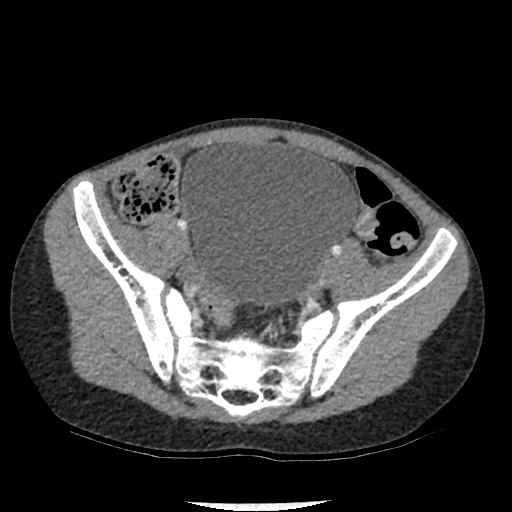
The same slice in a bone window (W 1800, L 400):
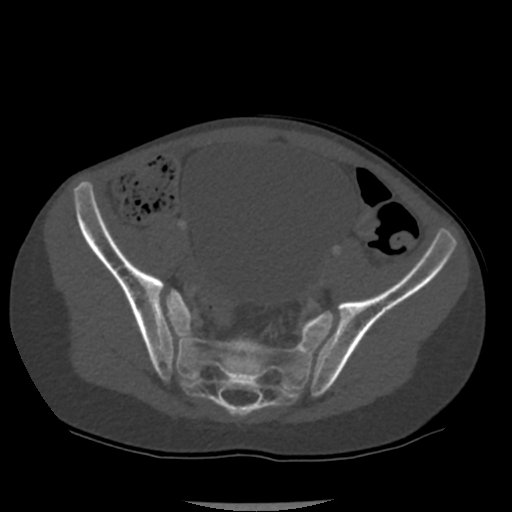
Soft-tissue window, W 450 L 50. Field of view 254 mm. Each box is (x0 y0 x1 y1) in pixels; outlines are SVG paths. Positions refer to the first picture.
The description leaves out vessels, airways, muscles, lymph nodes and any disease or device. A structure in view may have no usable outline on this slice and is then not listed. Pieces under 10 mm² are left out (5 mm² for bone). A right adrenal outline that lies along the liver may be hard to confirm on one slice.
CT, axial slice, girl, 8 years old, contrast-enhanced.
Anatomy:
- Large bowel: outline M160 152H170L180 162L178 212L148 225L124 221L112 203L110 179L115 173Z; outline M201 283H203L216 294L235 300L240 303L241 305L233 325L230 327H221L215 325L203 314L200 309L198 299V292Z; outline M355 165L366 167L379 176L417 217L422 231L421 238L404 257L396 260L381 259L370 252L354 233L353 227L361 209L353 176Z
- Bladder: outline M248 141L288 144L335 164L350 180L357 200V214L349 231L327 253L313 286L297 299L282 305H259L213 290L198 268L190 227L181 207L182 171L192 154L209 146Z
- Bone: outline M82 181L92 185L101 216L122 253L136 267L159 278L164 284L160 292V305L173 338L172 367L167 381L152 365L122 289L81 234L73 189Z; outline M171 289L180 294L194 316L189 323L192 337L207 342L248 339L274 352L281 348H294L302 338L301 327L329 311L333 315L332 325L312 353L308 379L294 402L287 407L266 406L242 416L232 415L206 397L188 395L182 388L183 378L176 368L179 338L166 315V296Z with a hole M197 364L217 365L225 374L224 379L214 380V395L192 390L203 380L199 377Z with a hole M271 370L278 371L282 381L276 387L264 388L258 377L263 371Z with a hole M225 387L251 388L257 398L254 403L243 407L225 404L219 398Z; outline M440 228L447 230L456 241L443 267L427 284L382 315L365 333L329 388L317 396L312 395L311 385L318 352L335 331L340 319L337 306L344 301L372 297L395 284L420 259Z
- Body surface (skin): outline M243 117L294 120L347 138L412 182L446 211L465 234L483 287L484 328L479 353L456 395L413 433L384 445L327 455H280L249 450L157 451L112 441L74 427L53 410L32 378L12 330L10 291L20 249L51 196L78 172L158 138L205 122Z